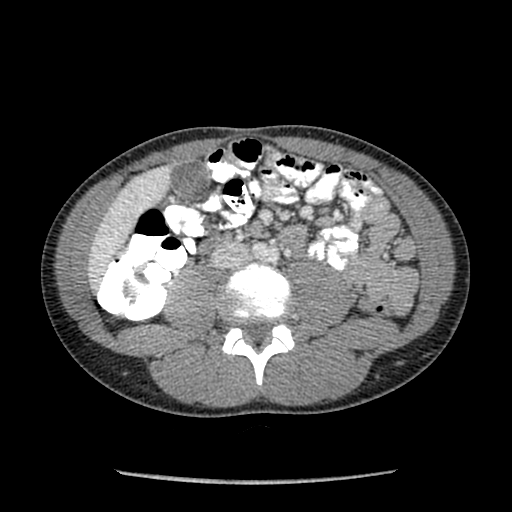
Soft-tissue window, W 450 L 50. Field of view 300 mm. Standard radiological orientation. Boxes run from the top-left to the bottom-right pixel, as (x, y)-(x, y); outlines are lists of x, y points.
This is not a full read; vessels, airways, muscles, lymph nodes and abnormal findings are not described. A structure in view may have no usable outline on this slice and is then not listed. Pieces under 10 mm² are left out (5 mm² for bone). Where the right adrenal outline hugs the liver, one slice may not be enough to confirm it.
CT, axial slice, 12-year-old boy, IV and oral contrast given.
On this slice:
The liver is at outline (166, 164) (169, 164) (170, 168) (165, 193) (139, 213) (125, 239) (108, 262) (97, 291) (93, 293) (90, 288) (88, 259) (95, 233) (104, 215) (132, 178). Large intestine at outline (153, 207) (161, 210) (168, 227) (179, 240) (192, 239) (196, 243) (196, 250) (188, 254) (184, 265) (171, 274) (161, 309) (149, 317) (131, 320) (102, 308) (97, 296) (106, 272) (139, 217); (221, 176)-(261, 213); (358, 296)-(390, 316). The small intestine is at outline (218, 186) (220, 201) (230, 212) (237, 214) (245, 213) (257, 205) (252, 217) (238, 227) (222, 231) (218, 226) (223, 215) (218, 211) (212, 211) (205, 216) (205, 231) (201, 236) (178, 234) (170, 225) (164, 208) (176, 203) (198, 202) (204, 199); outline (238, 136) (254, 136) (313, 160) (356, 166) (372, 178) (401, 221) (385, 256) (394, 265) (416, 270) (419, 274) (419, 288) (406, 314) (396, 313) (386, 297) (354, 292) (343, 276) (319, 261) (292, 258) (291, 248) (278, 239) (283, 228) (299, 224) (306, 228) (308, 239) (313, 242) (320, 230) (348, 222) (350, 208) (343, 200) (335, 196) (324, 203) (308, 204) (300, 189) (296, 202) (263, 201) (264, 185) (257, 163) (246, 178) (237, 173) (222, 181) (212, 179) (205, 156) (214, 147); (394, 235)-(416, 260). Gallbladder at (170, 160)-(209, 199). Bones: outline (277, 326) (284, 326) (288, 329) (293, 340) (293, 346) (287, 351) (276, 353) (269, 357) (263, 369) (261, 382) (257, 383) (254, 366) (248, 357) (245, 355) (226, 353) (223, 350) (222, 348) (226, 336) (232, 329) (239, 329) (241, 331) (242, 339) (255, 352) (259, 353) (272, 341) (272, 331); (230, 264)-(288, 317); (240, 312)-(246, 316). Skin surface: outline (287, 124) (344, 132) (382, 148) (417, 171) (450, 207) (467, 245) (469, 288) (463, 313) (446, 346) (424, 370) (393, 391) (359, 405) (324, 413) (190, 417) (145, 407) (101, 384) (67, 351) (44, 304) (42, 251) (50, 227) (64, 203) (108, 161) (161, 134) (202, 126) (253, 129).